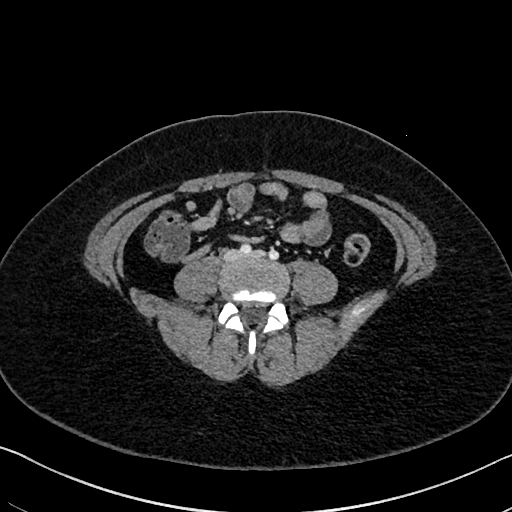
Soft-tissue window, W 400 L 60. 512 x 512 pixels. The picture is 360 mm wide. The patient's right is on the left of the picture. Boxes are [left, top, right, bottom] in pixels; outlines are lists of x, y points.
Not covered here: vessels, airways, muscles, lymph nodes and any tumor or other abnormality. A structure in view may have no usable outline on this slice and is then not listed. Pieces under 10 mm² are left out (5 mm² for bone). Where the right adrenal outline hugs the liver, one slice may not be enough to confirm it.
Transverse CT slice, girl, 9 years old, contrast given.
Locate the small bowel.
Outline 219,199 221,200 221,206 216,224 207,229 194,230 192,223 195,220 202,218; outline 273,180 282,183 287,188 288,195 284,201 282,201 275,195 268,195 257,192 253,194 251,204 248,210 245,212 238,211 228,203 227,193 232,187 241,183 263,183; [227, 234, 265, 243]; [251, 216, 263, 222]; outline 312,191 320,192 325,196 326,206 331,222 331,232 329,238 320,245 284,241 279,234 283,225 288,222 293,224 303,222 316,212 310,205 304,203 302,200 305,193.
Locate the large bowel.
Outline 164,210 171,210 180,214 191,226 190,246 186,255 190,255 210,243 211,245 204,255 190,262 168,263 152,257 147,253 143,244 145,235 150,224; [343, 232, 370, 266].
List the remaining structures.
Bone: outline 227,303 233,304 237,311 229,315 225,321 227,322 236,315 242,324 241,331 233,328 227,328 225,326 225,322 221,323 219,321 218,318 220,313; [233, 290, 275, 301]; [248, 331, 255, 353]; [264, 303, 287, 331]
Body surface (skin): outline 260,110 293,110 327,116 386,140 440,178 488,230 511,269 511,385 477,423 415,451 352,465 279,470 215,469 136,457 84,439 35,414 1,381 0,259 29,220 87,170 145,134 193,118